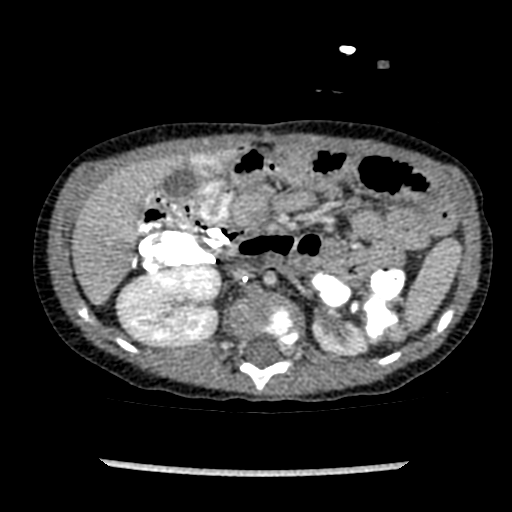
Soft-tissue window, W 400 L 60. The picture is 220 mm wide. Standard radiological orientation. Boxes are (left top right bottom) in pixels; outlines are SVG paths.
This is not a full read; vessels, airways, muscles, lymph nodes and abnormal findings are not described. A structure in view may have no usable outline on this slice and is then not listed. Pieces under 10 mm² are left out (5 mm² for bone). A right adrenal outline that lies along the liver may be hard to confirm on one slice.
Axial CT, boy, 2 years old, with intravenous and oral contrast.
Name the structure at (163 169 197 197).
Gallbladder.
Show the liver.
Outline M171 156H178L181 161L154 182L139 203L127 269L110 294L102 302L93 303L80 283L74 258L73 240L85 205L101 183L115 171Z.
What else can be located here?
- Right kidney: outline M201 264L212 267L219 275L214 296L198 304L215 311L217 323L209 337L187 345H157L140 341L124 327L117 304L128 285L158 270Z
- Large intestine: outline M153 189L164 194L177 206L204 243L218 255L217 262L169 264L150 272L132 268L140 210L145 197Z; (311 271 351 306); outline M385 265L398 266L405 272L398 307L407 338L403 341L374 343L367 338L363 321L350 311V305L372 272Z
- Small intestine: outline M254 142L346 147L417 162L435 174L452 193L457 207V226L448 234L432 235L423 246L406 247L403 250L404 264L394 261L376 263L356 288L345 277L323 267L297 271L276 262L227 256L206 242L175 201L191 198L201 183L200 176L188 163L190 155Z
- Spinal canal: (246 334 277 367)
- Left kidney: (314 317 367 356)
- Spleen: outline M446 239H452L460 246L461 256L459 262L433 312L420 326L410 331L406 325V311L410 294L429 253Z
- Bones: (80 308 86 317); (117 338 136 352); outline M278 362H289L290 364L284 372L273 374L261 389H258L253 379L247 373L243 372L240 369V366L243 363H250L258 369L263 370Z; outline M281 308L288 313V318L291 321V325L287 328V331L285 333L290 334L292 332H295L297 334V338L289 345L281 341L279 335L266 330V327L272 322V315Z; (379 352 400 364); (437 310 452 331)
- Skin surface: outline M300 119L353 121L405 132L446 151L474 177L491 233V276L475 322L445 358L402 387L381 395L322 403H255L193 400L142 389L98 367L66 344L50 323L38 296L33 274V243L44 201L72 160L106 139L159 124L269 123Z